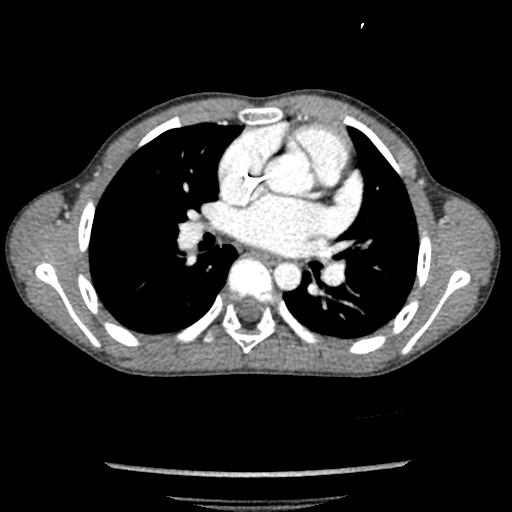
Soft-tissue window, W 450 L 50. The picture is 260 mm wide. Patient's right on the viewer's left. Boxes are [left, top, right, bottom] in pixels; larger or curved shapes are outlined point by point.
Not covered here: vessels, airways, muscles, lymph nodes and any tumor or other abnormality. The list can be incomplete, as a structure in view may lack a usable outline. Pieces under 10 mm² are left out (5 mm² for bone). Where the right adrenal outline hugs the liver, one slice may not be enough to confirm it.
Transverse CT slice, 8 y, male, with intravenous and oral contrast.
Structures:
| Organ or tissue | Where |
|---|---|
| Spinal canal | [237, 298, 262, 322] |
| Right lung | outline 198,124 238,126 240,131 217,160 217,197 203,201 197,209 189,207 185,211 186,218 175,224 177,250 174,255 184,261 185,268 193,266 198,257 208,251 200,248 208,234 213,237 213,248 231,246 236,256 230,262 225,280 213,301 200,317 171,331 138,331 116,318 94,284 90,269 90,239 96,210 114,177 143,146 169,130 with a hole 184,180 190,185 188,194 181,189; 52.5 cm² |
| Left lung | outline 353,128 375,147 398,176 407,194 417,232 415,273 403,303 392,317 361,335 337,328 331,332 313,329 292,313 284,299 287,292 300,286 306,274 309,280 305,292 310,298 319,300 322,310 327,311 331,301 339,304 341,309 356,310 361,316 376,316 354,302 330,293 330,290 342,286 356,298 362,296 346,281 347,256 356,250 360,254 374,242 373,237 362,240 343,237 360,213 366,185 349,131 with a hole 374,263 378,263 387,275 373,270 371,266; 28.7 cm² |
| Heart | outline 282,124 309,125 331,131 347,149 360,174 359,207 351,222 331,239 294,255 277,253 251,243 226,229 217,217 220,200 218,174 226,152 246,135; 38.9 cm² |
| Esophagus | [264, 256, 282, 263] |
| Bones | outline 41,263 48,263 53,267 57,281 74,313 99,343 98,346 94,345 91,342 81,328 74,321 61,296 55,288 47,282 41,280 36,275 35,270; [78, 203, 93, 250]; outline 81,275 89,282 95,292 97,304 95,312 92,312 88,308 82,297 78,285 78,278; outline 107,323 119,326 128,331 137,342 136,345 129,346 113,338 108,333 105,327; outline 175,117 177,117 179,120 179,126 170,127 145,143 140,143 146,134 154,128; outline 218,296 221,298 221,308 217,315 192,339 186,340 181,338 180,334 196,323 210,311; outline 229,305 233,308 235,316 239,323 239,327 234,330 235,332 246,335 259,335 261,332 258,328 258,324 261,321 264,312 267,309 269,310 271,318 274,323 273,331 252,346 248,352 245,352 243,350 243,347 232,337 226,330 227,328 223,324 226,316 227,307; [229, 259, 271, 300]; [240, 107, 280, 123]; outline 282,301 287,311 303,330 311,335 313,341 306,341 285,320 280,313 279,309 280,302; outline 346,116 362,123 375,134 388,149 395,162 398,165 401,164 399,167 399,171 393,167 371,139 363,131 346,120; [351, 336, 384, 353]; outline 412,302 415,302 417,304 415,313 402,330 397,333 395,332 394,327 396,317 406,306; outline 457,270 462,270 468,273 470,276 469,281 465,285 455,289 444,300 434,318 415,341 411,348 405,353 402,352 407,343 430,318 447,289 450,277; [417, 237, 431, 285] |
| Skin surface | outline 300,89 339,92 382,114 406,134 437,180 471,200 488,216 499,240 497,273 482,308 463,327 415,360 375,376 239,374 153,377 125,373 99,362 60,336 25,304 12,281 3,253 4,240 12,221 33,198 78,173 119,127 153,106 187,94 270,95 |